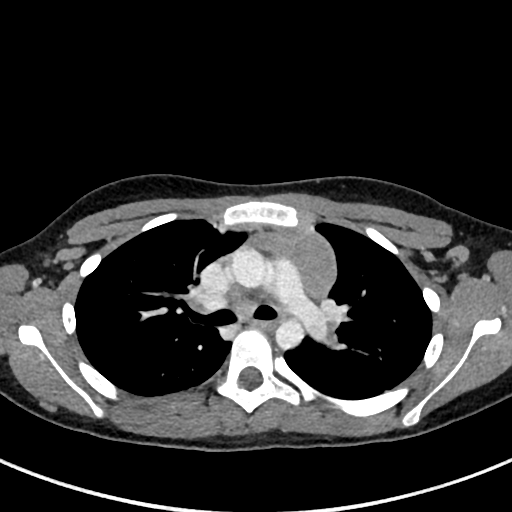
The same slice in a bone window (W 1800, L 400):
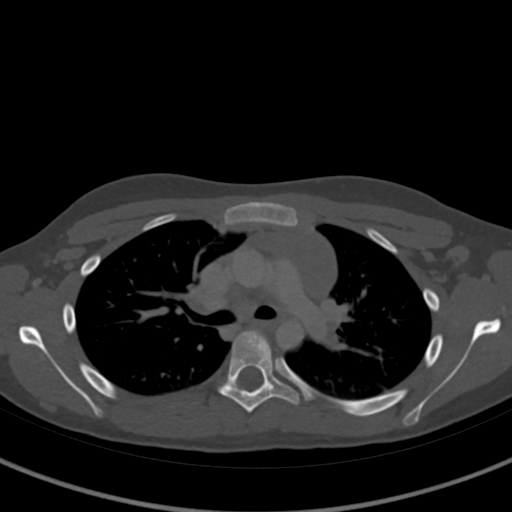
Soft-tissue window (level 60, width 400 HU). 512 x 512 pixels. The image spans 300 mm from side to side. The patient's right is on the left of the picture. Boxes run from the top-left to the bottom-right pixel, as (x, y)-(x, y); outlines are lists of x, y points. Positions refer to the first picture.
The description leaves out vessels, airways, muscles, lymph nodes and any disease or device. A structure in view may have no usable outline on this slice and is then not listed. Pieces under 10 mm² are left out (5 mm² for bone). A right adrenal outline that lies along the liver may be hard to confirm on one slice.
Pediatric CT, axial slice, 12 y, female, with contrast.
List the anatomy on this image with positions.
The right lung is at outline (184, 220) (203, 220) (221, 235) (228, 232) (244, 234) (244, 239) (234, 249) (195, 272) (194, 282) (186, 287) (185, 293) (178, 295) (190, 310) (202, 316) (219, 310) (231, 312) (234, 320) (216, 327) (219, 336) (229, 342) (230, 347) (219, 367) (200, 383) (157, 395) (133, 393) (105, 377) (86, 356) (76, 331) (78, 293) (86, 277) (120, 246) (148, 230) with a hole (162, 306) (168, 309) (165, 314) (142, 318) (144, 311). Spinal canal at outline (247, 368) (256, 369) (261, 377) (261, 382) (259, 385) (252, 389) (243, 387) (238, 381) (241, 373). Thymus: outline (284, 228) (314, 230) (327, 241) (333, 251) (336, 263) (335, 279) (325, 295) (318, 300) (313, 299) (308, 293) (300, 271) (290, 258) (274, 249) (248, 242) (248, 238) (253, 234). Esophagus: (260, 320)-(278, 336). The left lung is at outline (321, 224) (332, 224) (360, 234) (397, 258) (419, 288) (431, 316) (429, 341) (416, 367) (394, 386) (369, 397) (346, 399) (324, 393) (297, 374) (285, 358) (288, 352) (308, 339) (330, 350) (347, 347) (339, 341) (336, 331) (343, 322) (351, 320) (348, 314) (351, 306) (346, 302) (337, 303) (330, 295) (338, 277) (338, 263) (331, 243) (318, 230). Bones at outline (22, 325) (32, 325) (37, 329) (51, 357) (64, 373) (79, 388) (85, 392) (94, 404) (102, 411) (100, 416) (94, 413) (91, 406) (62, 377) (49, 358) (37, 346) (23, 344) (21, 342) (18, 335) (18, 330); outline (66, 303) (72, 306) (75, 317) (75, 327) (71, 333) (68, 333) (66, 331) (62, 320) (62, 309); outline (81, 362) (98, 372) (114, 387) (114, 398) (108, 397) (100, 393) (86, 380) (80, 371) (79, 365); (80, 254)-(100, 276); (142, 214)-(175, 230); outline (250, 330) (258, 331) (266, 339) (273, 362) (276, 358) (281, 357) (303, 382) (317, 392) (311, 399) (305, 399) (299, 387) (275, 368) (271, 372) (272, 375) (298, 394) (297, 404) (279, 397) (271, 397) (249, 412) (218, 391) (218, 388) (227, 379) (235, 338) (242, 332) with a hole (248, 365) (258, 368) (263, 376) (263, 383) (250, 392) (240, 389) (236, 383) (239, 372); outline (254, 201) (272, 202) (293, 208) (296, 212) (295, 216) (297, 223) (294, 226) (285, 226) (268, 222) (254, 221) (235, 222) (231, 224) (226, 224) (224, 222) (224, 214) (228, 208); outline (404, 388) (407, 391) (399, 401) (387, 409) (368, 416) (357, 416) (350, 414) (344, 411) (336, 403) (328, 399) (331, 398) (348, 401) (365, 400); outline (368, 228) (374, 229) (387, 239) (396, 248) (397, 253) (394, 253) (372, 239) (366, 232); outline (495, 318) (498, 318) (501, 323) (498, 331) (494, 334) (481, 335) (473, 343) (463, 363) (456, 372) (424, 403) (419, 412) (417, 421) (406, 425) (403, 422) (404, 417) (445, 379) (462, 358) (470, 343) (474, 326) (480, 320) (492, 320); (423, 288)-(439, 311); outline (436, 334) (441, 334) (442, 336) (442, 348) (435, 362) (430, 367) (427, 367) (424, 359) (425, 353) (430, 341). Skin surface: outline (143, 174) (175, 174) (236, 184) (329, 176) (375, 178) (417, 190) (466, 214) (510, 228) (510, 399) (434, 431) (398, 441) (347, 447) (205, 452) (95, 437) (46, 421) (1, 397) (1, 250) (35, 235) (90, 191) (115, 180).